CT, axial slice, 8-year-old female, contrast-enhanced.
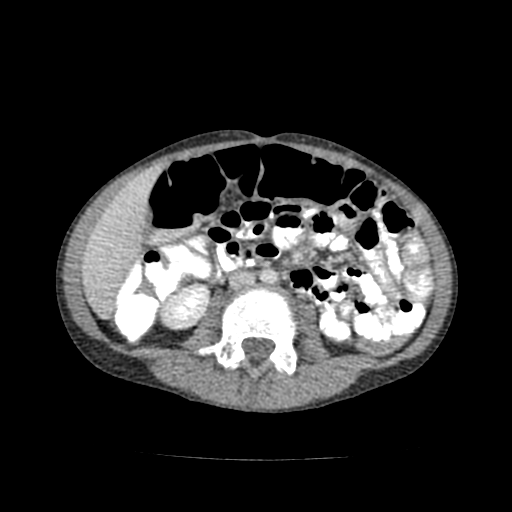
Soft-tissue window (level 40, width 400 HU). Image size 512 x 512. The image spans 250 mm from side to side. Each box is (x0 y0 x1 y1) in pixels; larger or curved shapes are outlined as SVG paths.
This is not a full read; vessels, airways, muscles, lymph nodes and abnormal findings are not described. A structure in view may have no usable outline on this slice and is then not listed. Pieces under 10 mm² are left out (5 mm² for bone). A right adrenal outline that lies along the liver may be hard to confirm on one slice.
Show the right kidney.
At (158 283 209 329).
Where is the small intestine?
Outline M369 179L389 189L411 212L429 250L433 293L414 334L334 343L321 331L317 306L296 297L282 275L271 266L235 271L220 286L210 283V280L217 279L219 267L204 231L221 211L230 189L247 201L332 210L344 204Z.
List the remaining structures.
Liver: outline M161 162L164 165L147 191L142 229L133 258L115 293L111 315L108 318L102 317L90 305L82 285L81 272L86 245L101 215L122 188L143 170Z
Large intestine: outline M249 141L289 144L360 168L367 175L345 199L330 207L246 198L230 185L216 213L202 231L215 261V277L195 279L174 288L160 301L152 323L139 337L124 336L114 324L117 299L144 238L154 183L165 167L177 158Z; (354 339 406 356)
Bones: outline M262 289L283 298L294 324L291 346L296 359L295 369L290 374L279 369L271 360L270 355L276 345L267 337H245L241 342L244 356L234 367H226L220 363L214 351L208 353L199 351L220 342L223 334V316L235 299L249 291Z
Skin surface: outline M224 130L265 140L288 135L328 140L387 171L426 204L451 246L457 269V297L443 339L421 366L396 381L330 405L294 412L256 413L207 405L125 381L102 371L81 353L64 325L56 295L58 255L73 219L101 186L135 162L186 138Z